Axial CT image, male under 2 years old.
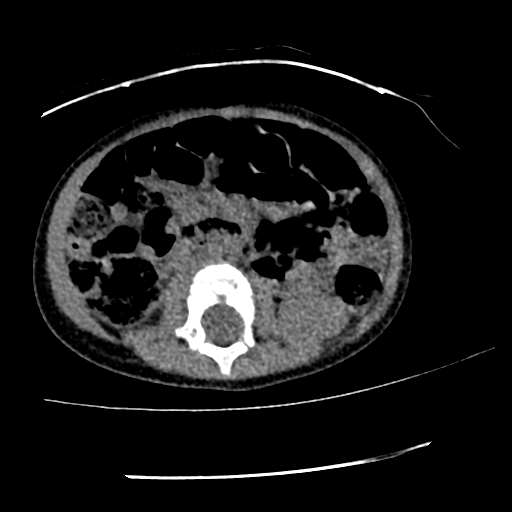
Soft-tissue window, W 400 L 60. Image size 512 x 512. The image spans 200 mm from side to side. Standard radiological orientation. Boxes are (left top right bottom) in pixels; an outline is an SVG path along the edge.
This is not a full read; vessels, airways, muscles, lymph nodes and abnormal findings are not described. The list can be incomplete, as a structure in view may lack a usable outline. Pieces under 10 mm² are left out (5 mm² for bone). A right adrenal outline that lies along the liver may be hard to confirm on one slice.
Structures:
Small intestine: outline M208 114H243L287 120L323 132L340 142L365 170L382 198L389 222L387 251L368 259L340 261L333 271L328 296L306 294L287 297L271 294L246 263L241 247L226 239L216 238L185 246L165 261L135 252H112L88 258L66 251L63 236L71 206L83 180L108 149L158 126Z. Large intestine: outline M112 255H142L150 258L159 266L163 276V297L155 312L147 320L128 328L111 325L88 311L73 291L67 274V263L72 257L101 260Z; (333 256 388 317). Left kidney at outline M298 297H322L337 302L349 314L350 319L347 327L342 332L315 345L297 346L284 340L279 335V305L282 300Z. Bones: outline M220 262L233 266L247 280L254 308L250 324L253 345L248 346L231 362L228 374L222 373L219 364L212 357L192 349L184 337L176 334V330L181 328L188 318L187 300L194 277L205 266Z with a hole M220 295H223L225 301L240 313L245 323L244 340L226 348L205 342V334L200 324L203 311L216 303Z. Skin surface at outline M243 102H273L310 112L358 140L385 167L399 191L411 234L409 279L391 322L370 344L344 361L312 375L255 391L170 387L115 373L81 357L48 326L34 291V244L42 213L54 187L93 146L143 114L162 108H223Z.